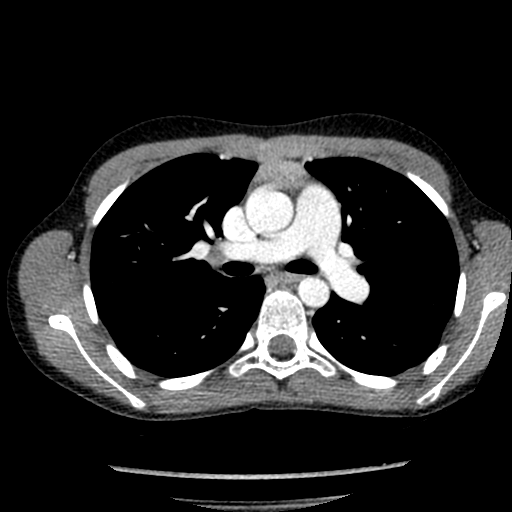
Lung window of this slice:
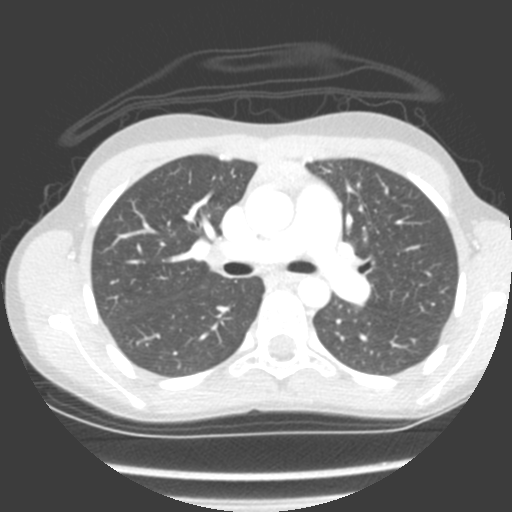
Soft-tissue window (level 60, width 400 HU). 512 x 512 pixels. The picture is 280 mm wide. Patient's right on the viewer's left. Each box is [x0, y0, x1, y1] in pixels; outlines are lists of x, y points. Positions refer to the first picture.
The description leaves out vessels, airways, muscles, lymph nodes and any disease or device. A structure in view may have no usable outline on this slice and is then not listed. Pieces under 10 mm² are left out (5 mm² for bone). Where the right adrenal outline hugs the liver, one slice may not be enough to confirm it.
CT, axial slice, 12-year-old male, with intravenous and oral contrast.
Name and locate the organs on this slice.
[{"structure": "vertebral canal", "location": ["[270, 335, 292, 355]"]},
{"structure": "right lung", "location": ["outline 193,154 208,154 225,161 246,160 253,162 256,168 242,197 223,214 220,233 204,217 200,224 204,235 186,252 173,256 171,260 191,258 205,263 223,276 240,272 248,277 258,276 264,291 254,320 231,355 208,369 169,377 133,363 103,322 92,289 92,242 102,219 130,186 163,164 with a hole 205,197 207,201 196,212 194,220 187,221 184,216 191,206"], "area": "area 78.7 cm²"},
{"structure": "left lung", "location": ["outline 342,158 372,162 416,186 441,213 457,254 453,307 436,345 421,361 389,375 367,373 343,363 324,346 312,321 332,295 361,307 370,296 372,287 367,272 359,270 368,260 359,257 353,245 343,239 343,228 350,228 352,216 347,213 343,219 342,203 334,191 308,168 316,160"], "area": "area 62.7 cm²"},
{"structure": "thymus", "location": ["outline 278,161 291,161 298,163 306,172 308,176 307,178 265,178 253,186 252,185 256,172 261,164"], "area": "area 2.6 cm²"},
{"structure": "esophagus", "location": ["[275, 272, 299, 283]"]},
{"structure": "bone", "location": ["outline 57,314 62,314 69,318 77,339 89,358 100,370 119,386 143,402 144,404 141,407 133,405 122,391 105,379 89,364 81,353 74,339 66,331 53,328 49,324 48,319 50,316", "[83, 285, 97, 323]", "outline 123,184 125,184 125,186 122,191 99,221 94,224 92,221 100,204 113,190", "outline 108,345 114,347 128,361 132,367 135,376 134,377 127,376 115,365 107,352", "outline 203,372 208,373 196,385 189,388 181,390 170,390 163,388 160,385 162,382 166,380 192,376", "outline 277,290 286,291 298,299 303,309 307,329 305,345 334,368 333,374 325,376 313,367 300,368 281,378 259,367 253,367 239,378 231,374 230,367 236,360 258,347 256,332 262,306 266,297 with a hole 279,333 292,337 297,348 295,355 286,362 277,362 269,356 267,350 270,338", "[241, 333, 253, 349]", "outline 312,332 315,334 319,343 333,358 334,361 311,347 309,344 309,340", "outline 339,364 363,374 389,378 393,380 395,383 389,388 373,388 362,385 357,382 354,377", "outline 408,173 419,177 437,192 447,207 447,214 445,214 408,176", "outline 490,292 501,292 505,295 505,299 487,315 478,338 467,357 445,381 437,396 431,400 434,395 432,393 425,397 419,403 418,400 437,385 451,371 469,347 478,329 481,318 481,312 483,309 483,300", "outline 441,346 446,347 445,354 442,360 432,371 429,373 424,373 424,366 428,358", "[455, 273, 466, 315]"]},
{"structure": "body surface (skin)", "location": ["outline 342,113 385,116 421,131 444,150 471,190 510,220 510,301 489,360 475,386 461,402 441,413 415,418 258,409 184,421 143,421 111,413 90,403 58,385 33,365 18,343 8,316 8,269 25,236 60,203 88,159 108,139 140,122 170,115 201,116 249,124 286,124"]}]